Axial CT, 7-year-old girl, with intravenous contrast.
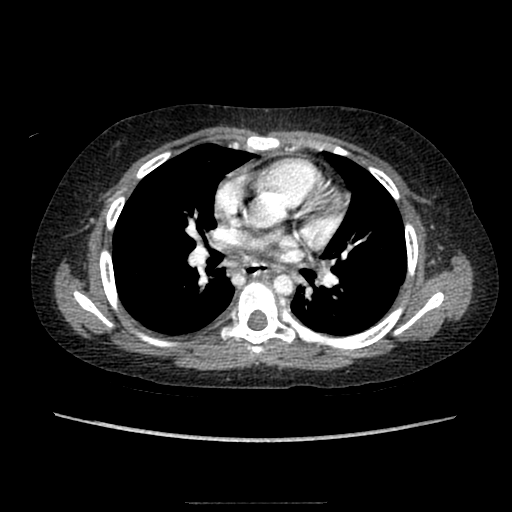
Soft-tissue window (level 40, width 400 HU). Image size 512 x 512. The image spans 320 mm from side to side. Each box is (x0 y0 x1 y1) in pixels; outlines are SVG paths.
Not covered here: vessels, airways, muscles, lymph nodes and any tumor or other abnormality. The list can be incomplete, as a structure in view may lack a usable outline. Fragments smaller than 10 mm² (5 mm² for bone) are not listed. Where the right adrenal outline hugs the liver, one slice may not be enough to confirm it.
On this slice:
[{"structure": "right lung", "location": ["outline M200 144H216L251 155L247 161L226 173L217 184L213 196L215 226L201 233L196 227L198 213L195 211L187 216L184 228L195 242L186 261L197 271L199 289L203 290L209 281L207 260L210 252L215 250L222 255L217 266L223 268L233 287V295L228 305L203 327L187 333H162L143 325L124 307L114 276L112 238L118 218L140 181L168 160Z"]},
{"structure": "heart", "location": ["outline M283 152L307 154L328 164L342 180L348 198L345 214L329 241L316 253L294 261L271 260L238 249L223 234L214 211L216 191L229 173L261 156Z"]},
{"structure": "esophagus", "location": ["(239 262 269 277)"]},
{"structure": "spinal canal", "location": ["(248 312 265 329)"]},
{"structure": "left lung", "location": ["outline M327 152L343 156L362 167L388 192L401 217L405 241V276L391 305L373 324L347 335L316 331L303 323L291 308L298 289L310 301L315 287L332 288L340 283L332 271L339 259L324 257L323 253L346 215L352 193L326 159L324 154Z with a hole M363 237L366 239L345 260L338 258L350 239L355 241Z", "(302 269 315 283)"]},
{"structure": "bones", "location": ["outline M74 292H78L85 296L95 306L98 311L111 323V325H107L93 312L83 308L76 300Z", "(99 252 116 306)", "outline M121 197L123 198V205L117 216L115 223L110 228L108 227L106 221L108 210L113 202Z", "outline M165 153L169 154L165 160L143 176L139 177L137 175L139 169L144 164L153 158Z", "(146 338 164 345)", "outline M257 283L271 291L277 310L278 321L286 328L293 330L294 336L290 342L284 341L279 337H270L259 343H253L245 338H236L229 334L224 337L222 336V331L225 328L230 332L240 322L238 319L240 297L247 291L251 284Z with a hole M255 309H260L266 315L268 323L259 331L251 330L246 325L249 314Z", "(248 136 278 149)", "(252 346 262 352)", "outline M284 310L297 324L319 336L320 340L303 339L296 329L292 326V324L289 321L284 320L282 317Z", "outline M398 310L400 311V313L392 327L373 343L353 349L339 348L331 343L332 340L341 339L345 337L347 338L361 334L376 326L392 313Z", "(334 147 346 154)", "outline M370 168L382 172L392 181L398 193L397 198H395L371 172Z", "outline M438 292L443 294V299L438 306L426 311L401 332L397 334L394 332L408 322L427 303L429 299Z", "(405 226 418 273)"]},
{"structure": "skin surface", "location": ["outline M181 104L252 108L348 106L384 114L416 130L437 148L458 174L491 243L497 265L498 292L493 312L484 328L461 350L417 373L385 383L344 389L297 387L258 391L174 387L105 371L70 354L46 331L32 299V248L44 212L69 166L104 130L124 118Z"]}]